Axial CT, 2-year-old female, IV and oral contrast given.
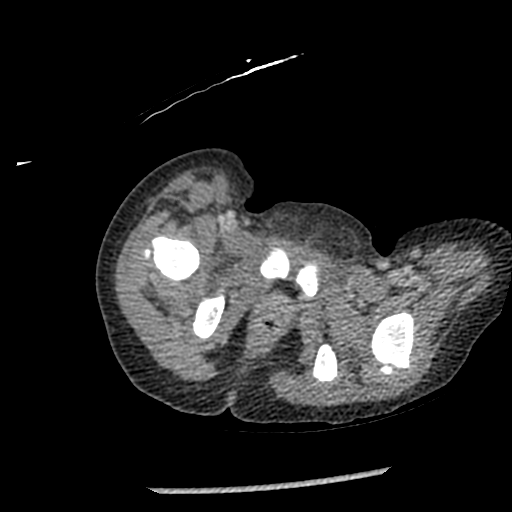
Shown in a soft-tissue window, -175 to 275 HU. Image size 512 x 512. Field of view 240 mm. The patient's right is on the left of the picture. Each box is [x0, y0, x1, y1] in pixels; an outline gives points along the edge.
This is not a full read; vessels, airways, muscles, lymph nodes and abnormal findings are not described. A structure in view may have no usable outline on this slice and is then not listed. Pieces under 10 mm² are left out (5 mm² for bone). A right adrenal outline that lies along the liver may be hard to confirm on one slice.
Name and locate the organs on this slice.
Right proximal femur: [145, 235, 200, 280]; about 4.3 cm² on this slice
Rectum: [249, 306, 285, 345]; about 2.6 cm² on this slice
Left proximal femur: [370, 312, 413, 376]; about 4.9 cm² on this slice
Other bones: [193, 296, 224, 338]; [260, 249, 289, 278]; [296, 264, 317, 296]; [313, 344, 337, 381]
Outer skin contour: outline 208,148 225,150 243,164 252,184 253,195 246,203 249,209 262,211 289,201 333,206 357,219 372,237 377,251 383,255 389,254 395,242 409,231 441,220 477,218 510,230 510,291 455,375 439,389 390,413 344,425 270,425 227,415 196,415 174,409 140,390 118,362 104,326 96,292 98,253 116,211 146,175 177,156